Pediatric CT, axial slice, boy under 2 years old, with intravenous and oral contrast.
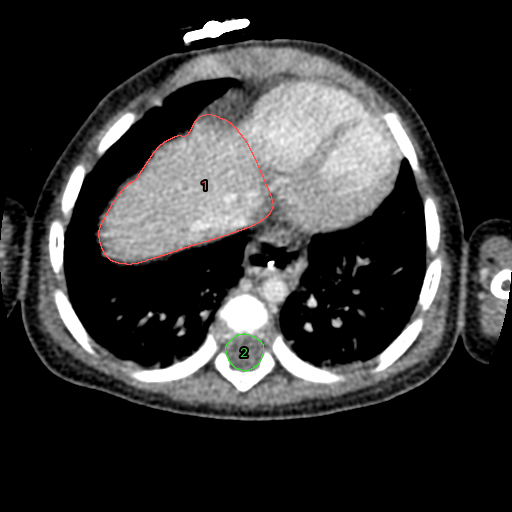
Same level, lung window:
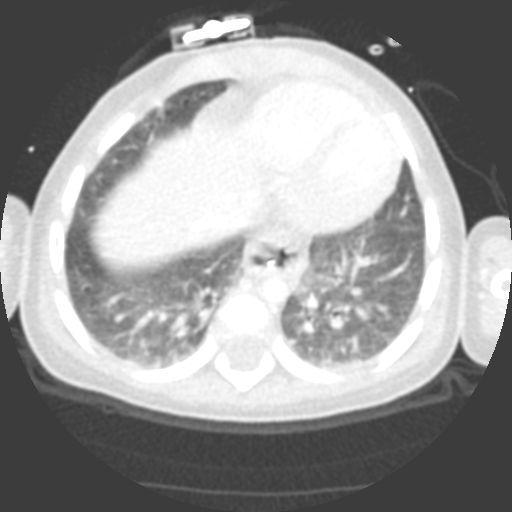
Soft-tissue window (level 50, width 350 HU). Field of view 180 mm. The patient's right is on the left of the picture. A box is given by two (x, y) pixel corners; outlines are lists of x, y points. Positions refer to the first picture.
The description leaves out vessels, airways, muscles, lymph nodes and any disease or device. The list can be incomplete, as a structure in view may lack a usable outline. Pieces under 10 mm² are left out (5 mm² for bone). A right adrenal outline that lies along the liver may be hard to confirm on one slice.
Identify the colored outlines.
1: liver
2: vertebral canal
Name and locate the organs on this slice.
Right lung: outline (210, 80) (227, 80) (229, 83) (221, 94) (202, 107) (187, 127) (161, 139) (149, 139) (150, 144) (141, 163) (125, 175) (106, 197) (95, 216) (91, 236) (99, 256) (120, 272) (154, 268) (188, 252) (212, 248) (237, 236) (243, 238) (241, 256) (223, 291) (220, 293) (207, 287) (199, 292) (192, 305) (200, 324) (206, 326) (197, 345) (183, 353) (170, 352) (163, 359) (148, 360) (133, 355) (122, 357) (94, 337) (74, 307) (64, 263) (66, 233) (84, 181) (105, 154) (148, 112) (161, 108) (169, 96) (186, 86) with a hole (157, 308) (168, 314) (166, 320) (159, 322) (154, 317) (136, 330) (137, 321) (149, 309) with a hole (183, 312) (187, 315) (188, 331) (177, 338) (170, 327); (202, 294)-(211, 307). The liver is at outline (205, 114) (227, 120) (247, 142) (271, 195) (273, 206) (270, 213) (244, 229) (145, 261) (126, 264) (110, 260) (101, 248) (98, 230) (111, 204) (120, 191) (138, 176) (160, 144) (174, 136) (186, 135) (194, 121). Vertebral canal: outline (243, 333) (254, 336) (263, 344) (263, 354) (259, 363) (253, 368) (246, 371) (235, 368) (228, 360) (225, 351) (226, 344) (236, 335). Heart at outline (293, 79) (327, 82) (351, 93) (384, 121) (399, 149) (394, 181) (381, 202) (365, 216) (318, 234) (297, 231) (286, 224) (260, 161) (238, 126) (262, 95) (277, 84). The esophagus is at outline (263, 241) (283, 242) (296, 248) (301, 255) (301, 264) (299, 268) (294, 273) (284, 277) (259, 277) (250, 273) (245, 266) (245, 260) (251, 249) (256, 244). Left lung: outline (404, 160) (415, 179) (425, 224) (425, 271) (408, 321) (384, 349) (368, 359) (335, 365) (316, 365) (303, 359) (282, 333) (279, 314) (288, 296) (300, 285) (308, 264) (310, 244) (319, 236) (349, 228) (371, 215) (392, 190). Bone at (49, 222)-(63, 271); outline (57, 292) (61, 292) (66, 298) (85, 332) (87, 343) (91, 351) (87, 350) (75, 338) (62, 319) (56, 303) (55, 295); (62, 166)-(83, 212); (99, 114)-(133, 151); outline (210, 335) (212, 336) (216, 346) (214, 352) (202, 365) (188, 375) (167, 381) (144, 381) (134, 376) (134, 374) (137, 372) (162, 370) (169, 368) (177, 363) (183, 362) (196, 353) (204, 345); outline (221, 353) (223, 353) (227, 358) (229, 363) (228, 366) (233, 371) (234, 370) (240, 372) (250, 372) (256, 370) (259, 367) (260, 362) (265, 353) (268, 353) (271, 356) (273, 360) (273, 365) (270, 370) (261, 378) (249, 388) (242, 391) (239, 390) (217, 368) (215, 361); outline (244, 294) (249, 295) (260, 302) (263, 305) (267, 315) (266, 321) (250, 333) (245, 330) (240, 332) (235, 331) (220, 315) (220, 312) (230, 300); outline (278, 337) (281, 338) (285, 346) (301, 361) (314, 368) (323, 370) (339, 378) (330, 382) (315, 382) (295, 375) (282, 364) (273, 350) (274, 342); outline (417, 320) (421, 320) (421, 327) (412, 342) (389, 365) (383, 369) (377, 370) (381, 362) (380, 356) (411, 324); outline (389, 113) (395, 115) (411, 143) (416, 159) (416, 169) (412, 166) (409, 159) (400, 149) (391, 129) (384, 118) (384, 116); (420, 259)-(440, 309); (425, 199)-(439, 251); (490, 269)-(510, 298). Body surface (skin) at outline (260, 36) (326, 44) (375, 69) (405, 96) (423, 121) (461, 207) (465, 235) (469, 236) (484, 221) (510, 222) (511, 282) (507, 303) (510, 310) (491, 345) (487, 362) (470, 356) (459, 338) (446, 363) (436, 373) (417, 387) (386, 401) (317, 417) (242, 421) (183, 415) (133, 403) (67, 381) (39, 358) (26, 334) (20, 305) (11, 310) (1, 303) (0, 235) (4, 214) (1, 208) (20, 202) (31, 213) (50, 171) (92, 110) (111, 90) (139, 70) (174, 52) (215, 47) (225, 41) (238, 43).